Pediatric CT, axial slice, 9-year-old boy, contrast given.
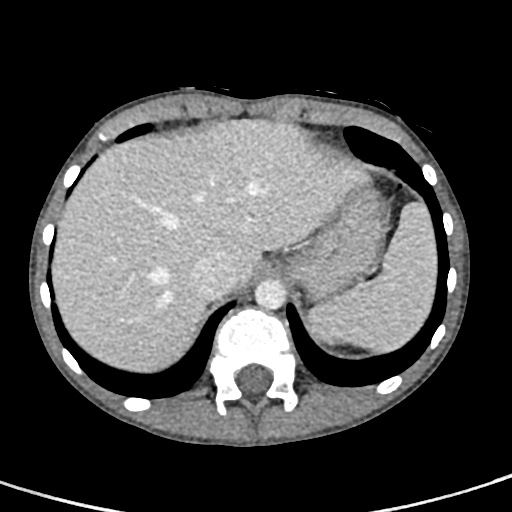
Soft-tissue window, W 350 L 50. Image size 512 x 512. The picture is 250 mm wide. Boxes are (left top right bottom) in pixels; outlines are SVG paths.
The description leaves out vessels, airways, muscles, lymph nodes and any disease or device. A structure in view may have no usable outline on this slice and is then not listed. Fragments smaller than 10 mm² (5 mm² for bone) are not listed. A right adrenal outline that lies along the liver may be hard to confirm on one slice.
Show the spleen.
Outline M413 201L425 205L435 240V288L423 323L409 339L388 351L375 352L351 343H324L310 330L308 312L382 272L383 258L399 227L402 208Z.
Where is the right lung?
Outline M224 307L227 309L215 326L209 354L197 378L186 389L164 397L125 395L95 381L62 342L56 330L54 316L55 308L63 329L73 343L96 362L119 372L152 376L179 364L195 346L212 315Z; (120 125 150 140).
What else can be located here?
- Liver: outline M232 120L274 121L295 126L314 146L362 166L371 184L349 189L312 234L285 247L263 250L244 284L239 282L237 272L227 258L209 255L196 260L190 268L187 282L203 300L204 309L188 346L172 362L156 369H133L97 357L85 349L68 329L53 280L60 227L76 188L91 166L115 146L144 138L193 134Z
- Spinal canal: (236 364 272 398)
- Stomach: outline M357 187L372 188L385 201L387 228L381 258L365 280L311 303L278 270L276 254L284 248L313 239L343 197Z
- Left lung: outline M352 126L394 142L418 166L441 211L449 266L445 278L443 316L420 355L402 371L379 381L364 385H335L314 374L300 356L288 320L287 308L290 305L295 309L305 333L324 354L357 362L391 354L411 342L428 321L438 288V241L426 200L394 167L359 157L344 135L345 130Z
- Bones: (40 284 49 305); (43 225 53 243); (63 351 79 371); (64 166 78 185); (125 398 148 411); outline M245 310L259 311L276 319L285 331L288 343L286 351L293 358L291 387L296 397L295 405L289 410L280 397L268 394L274 378L272 370L256 362L247 363L235 371L233 378L240 395L223 402V413L218 409V388L211 371L212 361L219 353L218 336L228 320Z; (378 377 400 393); (423 166 435 183); (432 327 444 345); (444 215 451 232); (448 270 455 289)
- Skin surface: outline M177 88H197L242 98L301 93L356 101L396 115L424 144L441 170L463 217L469 250V282L461 321L449 349L432 373L397 404L359 425L321 437L252 447L207 445L167 439L118 419L88 399L60 371L42 339L30 299V251L42 206L64 163L96 122L128 102Z